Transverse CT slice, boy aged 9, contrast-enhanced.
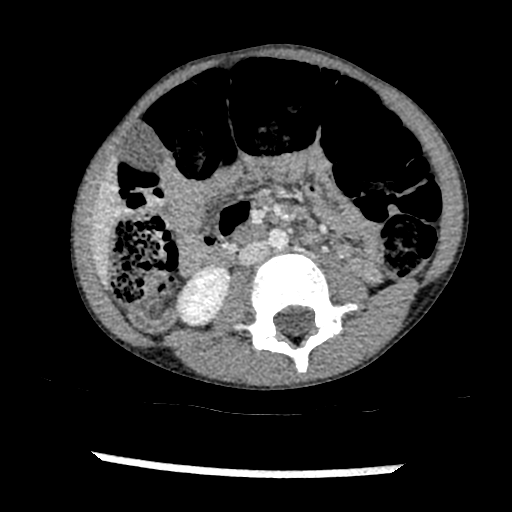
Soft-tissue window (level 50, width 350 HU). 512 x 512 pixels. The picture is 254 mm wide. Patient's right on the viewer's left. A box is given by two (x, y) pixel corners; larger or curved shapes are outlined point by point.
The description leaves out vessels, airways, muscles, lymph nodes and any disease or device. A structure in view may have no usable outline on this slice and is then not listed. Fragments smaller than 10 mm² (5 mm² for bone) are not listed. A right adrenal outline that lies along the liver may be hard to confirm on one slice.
Structures:
The liver is at outline (114, 154) (116, 155) (114, 170) (116, 202) (108, 241) (106, 286) (104, 288) (98, 276) (93, 259) (92, 222) (98, 188) (108, 162). Large intestine: outline (118, 158) (138, 170) (159, 174) (165, 190) (163, 213) (179, 244) (181, 283) (174, 301) (177, 316) (174, 323) (158, 336) (137, 330) (108, 292) (111, 231) (118, 203); outline (262, 54) (310, 61) (359, 78) (377, 91) (415, 133) (431, 161) (443, 194) (439, 241) (432, 257) (419, 271) (400, 280) (391, 279) (383, 271) (379, 259) (380, 224) (362, 216) (337, 188) (316, 142) (302, 151) (280, 157) (241, 154) (231, 165) (218, 168) (206, 181) (192, 181) (178, 173) (162, 141) (140, 118) (142, 112) (169, 88) (205, 68). The gallbladder is at (118, 120)-(166, 170). Small intestine at outline (314, 144) (335, 188) (362, 218) (378, 225) (377, 260) (387, 281) (371, 289) (360, 277) (348, 271) (326, 267) (321, 258) (300, 241) (298, 231) (289, 226) (272, 227) (263, 239) (243, 245) (231, 267) (218, 263) (202, 265) (185, 279) (180, 269) (182, 247) (166, 214) (167, 189) (158, 171) (168, 157) (181, 178) (200, 184) (211, 180) (219, 169) (232, 166) (241, 156) (276, 159) (298, 154). Right kidney at (177, 265)-(230, 326). The skeleton is at outline (285, 254) (302, 255) (315, 265) (323, 276) (328, 299) (333, 306) (356, 306) (340, 316) (341, 329) (338, 333) (309, 351) (303, 372) (298, 370) (292, 356) (256, 348) (249, 329) (236, 329) (233, 326) (239, 322) (252, 325) (256, 321) (252, 295) (257, 285) (255, 279) (258, 270) (269, 260) with a hole (291, 303) (312, 308) (317, 326) (310, 331) (305, 345) (297, 349) (292, 349) (286, 343) (272, 321) (277, 311). The outer skin contour is at outline (282, 45) (310, 48) (340, 59) (400, 91) (427, 114) (448, 142) (461, 169) (467, 194) (467, 232) (457, 265) (434, 303) (404, 336) (375, 360) (343, 377) (316, 385) (275, 390) (241, 389) (164, 369) (128, 351) (98, 326) (82, 301) (72, 270) (71, 215) (78, 186) (93, 154) (119, 120) (160, 80) (193, 62).